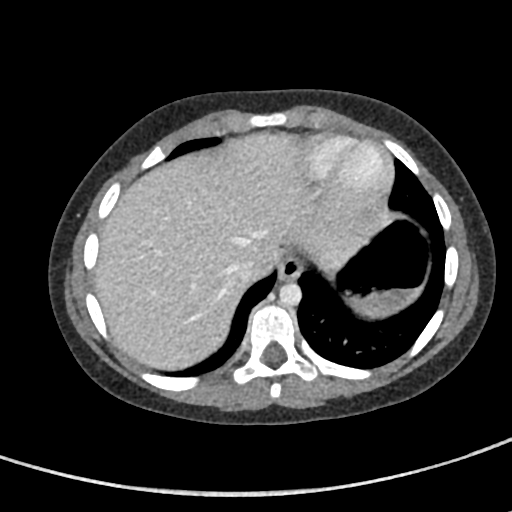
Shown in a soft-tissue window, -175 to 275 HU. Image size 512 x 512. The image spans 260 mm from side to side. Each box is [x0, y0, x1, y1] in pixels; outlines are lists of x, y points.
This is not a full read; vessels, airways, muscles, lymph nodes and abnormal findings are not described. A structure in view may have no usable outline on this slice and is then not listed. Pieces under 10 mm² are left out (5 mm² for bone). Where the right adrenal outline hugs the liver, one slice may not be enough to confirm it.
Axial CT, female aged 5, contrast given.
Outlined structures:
Liver: outline 265,132 288,132 295,136 295,164 307,198 321,216 335,224 356,229 374,226 385,216 383,222 353,252 334,265 321,264 297,249 285,251 243,290 221,343 200,360 185,367 162,369 134,359 114,340 94,286 100,235 117,199 133,183 170,162 235,138
Right lung: [172, 139, 217, 156]; outline 270,276 274,277 273,283 265,296 249,309 246,315 245,330 237,346 221,364 213,368 207,367 205,362 224,346 230,336 236,311 244,295 255,284
Spinal canal: [263, 341, 287, 367]
Esophagus: [281, 256, 299, 279]
Heart: outline 322,130 339,130 374,140 390,155 393,180 383,212 376,222 354,226 335,221 321,213 311,200 297,162 296,146 303,136
Left lung: outline 398,161 415,177 433,203 445,250 443,284 434,311 405,350 378,365 357,367 321,355 304,336 298,321 298,311 304,299 299,280 304,274 313,275 333,303 333,309 342,314 341,322 337,324 339,327 348,331 347,324 353,322 372,327 381,336 386,332 379,325 410,309 424,295 435,263 434,241 428,228 410,207 391,197 with a hole 345,332 350,342 344,349 341,339 with a hole 368,343 373,343 378,348 378,351 373,352 369,357 367,355; [342, 279, 358, 288]; [376, 279, 420, 287]
Stomach: outline 395,212 412,217 427,233 430,261 425,285 420,295 400,311 381,316 361,313 340,298 327,273 360,249
Skeleton: [84, 235, 97, 266]; outline 89,296 92,296 99,305 105,325 105,330 103,332 99,331 90,316 86,304 86,299; [99, 185, 119, 216]; [144, 149, 162, 166]; [145, 374, 195, 390]; outline 268,306 280,308 289,315 293,325 293,344 302,356 305,344 323,359 341,366 362,370 366,376 361,379 349,379 319,372 311,379 304,379 295,373 276,372 271,375 257,376 242,383 238,382 234,374 248,361 252,351 250,332 254,315 with a hole 272,340 281,344 287,354 286,361 277,370 272,370 260,360 263,349; [252, 114, 284, 125]; [271, 385, 279, 396]; [388, 143, 416, 170]; outline 438,312 441,314 441,320 435,332 418,351 414,352 413,348 416,341 432,317; [434, 197, 450, 226]; [444, 249, 457, 283]
Outer skin contour: outline 275,89 336,90 374,98 406,113 439,141 469,183 491,233 496,274 485,324 461,362 434,385 405,401 347,417 280,425 229,425 173,417 123,401 99,386 83,370 54,316 48,265 62,213 100,156 150,112 199,94